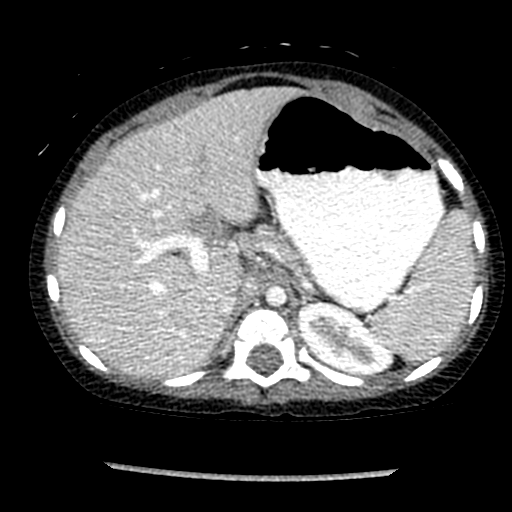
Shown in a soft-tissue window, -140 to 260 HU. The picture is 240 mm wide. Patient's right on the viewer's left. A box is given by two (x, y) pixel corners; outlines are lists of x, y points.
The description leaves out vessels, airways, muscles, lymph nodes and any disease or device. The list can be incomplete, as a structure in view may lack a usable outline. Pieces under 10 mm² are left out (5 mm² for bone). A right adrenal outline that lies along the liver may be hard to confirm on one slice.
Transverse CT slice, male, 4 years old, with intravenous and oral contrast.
On this slice:
Spinal canal at (248, 347)-(280, 374). Liver: outline (266, 87) (293, 87) (304, 91) (283, 100) (260, 130) (253, 156) (253, 217) (243, 223) (227, 218) (219, 221) (238, 254) (240, 276) (214, 349) (197, 366) (176, 373) (135, 375) (118, 369) (80, 335) (64, 301) (62, 248) (66, 227) (78, 199) (107, 156) (130, 136) (171, 121) (220, 95); 91.1 cm². Spleen: outline (457, 208) (467, 214) (472, 248) (472, 274) (465, 313) (455, 337) (445, 348) (429, 358) (407, 362) (377, 336) (369, 318) (406, 289) (440, 226); 19.2 cm². Stomach: outline (306, 93) (331, 100) (409, 139) (428, 159) (439, 181) (444, 208) (437, 226) (401, 286) (380, 305) (364, 313) (348, 308) (318, 284) (297, 245) (278, 220) (273, 198) (256, 182) (256, 149) (264, 126) (286, 100); 60.2 cm². The pancreas is at outline (240, 234) (254, 234) (265, 237) (276, 236) (286, 240) (293, 247) (299, 257) (310, 285) (303, 283) (295, 273) (277, 255) (273, 253) (259, 251) (255, 254) (255, 256) (247, 255) (241, 250) (237, 243) (237, 237); 3.1 cm². The left adrenal gland is at outline (292, 284) (319, 300) (307, 300) (304, 304) (301, 304) (301, 295). Left kidney at outline (315, 304) (337, 306) (359, 320) (390, 353) (390, 364) (379, 372) (364, 374) (335, 367) (320, 359) (306, 342) (298, 322) (301, 310); 9.5 cm². Bones at (47, 275)-(59, 301); (53, 207)-(65, 235); (79, 345)-(106, 370); (165, 372)-(204, 386); outline (259, 309) (274, 311) (285, 322) (287, 333) (281, 339) (283, 341) (290, 337) (293, 341) (296, 363) (309, 372) (306, 380) (300, 381) (294, 377) (283, 377) (270, 385) (263, 386) (249, 378) (229, 379) (224, 376) (234, 363) (234, 342) (240, 339) (237, 333) (241, 323) (248, 314) with a hole (260, 342) (274, 345) (281, 352) (284, 360) (283, 364) (266, 378) (257, 374) (245, 363) (248, 352); outline (303, 347) (305, 348) (307, 354) (314, 361) (322, 366) (325, 366) (331, 370) (342, 374) (359, 378) (362, 380) (362, 383) (359, 385) (343, 385) (326, 377) (311, 364) (305, 361) (301, 361) (299, 359) (299, 351); (405, 357)-(441, 381); (438, 159)-(463, 191); (468, 286)-(482, 323); (471, 221)-(484, 251). Skin surface: outline (272, 60) (327, 62) (375, 78) (420, 107) (455, 144) (493, 208) (507, 265) (501, 307) (486, 343) (468, 370) (448, 391) (428, 403) (396, 412) (370, 411) (336, 419) (243, 413) (171, 414) (121, 405) (88, 392) (70, 375) (51, 348) (38, 324) (30, 298) (28, 264) (31, 239) (48, 191) (88, 132) (128, 98) (159, 82) (194, 70).